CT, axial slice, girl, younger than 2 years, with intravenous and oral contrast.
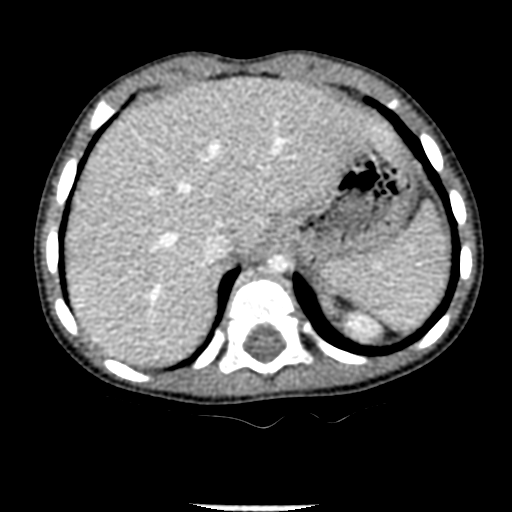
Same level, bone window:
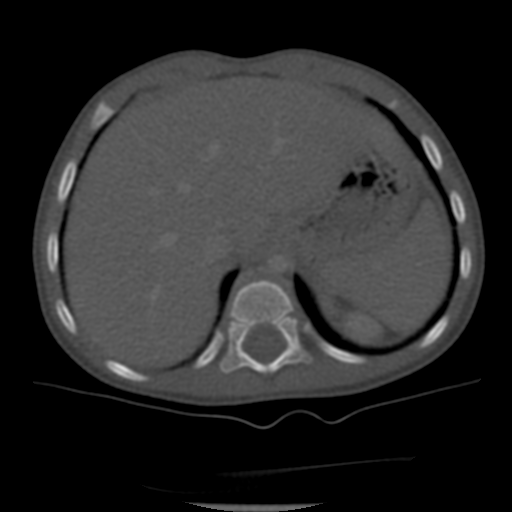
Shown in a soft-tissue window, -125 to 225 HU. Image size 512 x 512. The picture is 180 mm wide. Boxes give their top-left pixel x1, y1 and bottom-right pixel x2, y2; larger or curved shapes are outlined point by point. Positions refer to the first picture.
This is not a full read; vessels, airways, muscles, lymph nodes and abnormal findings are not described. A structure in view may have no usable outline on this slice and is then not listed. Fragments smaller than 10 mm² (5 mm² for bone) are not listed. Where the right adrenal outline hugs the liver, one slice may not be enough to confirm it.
On this slice:
| Label | Position |
|---|---|
| Liver | outline [240, 77, 297, 79, 338, 90, 381, 116, 405, 149, 400, 153, 386, 144, 363, 145, 343, 160, 328, 182, 289, 202, 255, 244, 220, 276, 211, 324, 193, 349, 159, 367, 143, 367, 123, 361, 99, 349, 87, 338, 70, 299, 64, 244, 76, 188, 85, 164, 111, 123, 133, 103, 172, 88] |
| Right lung | x1=220 y1=271 x2=236 y2=303 |
| Spinal canal | outline [259, 327, 272, 328, 276, 330, 281, 335, 283, 340, 281, 350, 275, 356, 269, 359, 260, 359, 254, 357, 247, 351, 244, 346, 244, 340, 247, 334, 252, 329] |
| Stomach | outline [364, 151, 391, 153, 409, 169, 416, 183, 415, 198, 409, 212, 396, 228, 369, 245, 325, 257, 310, 265, 303, 264, 293, 258, 288, 249, 287, 236, 291, 226, 346, 163] |
| Left lung | outline [296, 276, 298, 276, 306, 285, 323, 319, 344, 340, 361, 348, 387, 350, 377, 353, 351, 351, 339, 347, 325, 339, 318, 332, 298, 299, 294, 286, 294, 278]; outline [381, 108, 384, 108, 394, 114, 418, 140, 429, 165, 437, 176, 440, 189, 437, 187, 431, 178, 424, 164, 407, 143, 391, 120, 381, 111]; x1=431 y1=305 x2=444 y2=321 |
| Spleen | outline [427, 200, 435, 206, 449, 240, 446, 283, 432, 310, 412, 329, 399, 331, 331, 287, 324, 276, 324, 265, 331, 258, 369, 252, 388, 245, 404, 231] |
| Left kidney | outline [355, 312, 370, 316, 379, 323, 382, 329, 382, 334, 376, 341, 370, 343, 361, 343, 352, 339, 346, 334, 342, 326, 342, 320, 346, 315] |
| Bones | x1=46 y1=227 x2=57 y2=272; x1=55 y1=299 x2=76 y2=333; x1=56 y1=160 x2=75 y2=203; x1=91 y1=101 x2=113 y2=128; x1=105 y1=360 x2=147 y2=381; x1=195 y1=330 x2=224 y2=368; outline [258, 280, 275, 282, 288, 295, 293, 310, 287, 314, 297, 320, 295, 327, 299, 343, 311, 360, 285, 363, 273, 372, 259, 372, 243, 366, 225, 373, 220, 369, 220, 363, 228, 351, 230, 342, 228, 326, 232, 319, 229, 315, 231, 303, 241, 287] with a hole [264, 321, 274, 325, 287, 342, 287, 347, 267, 364, 252, 358, 241, 345, 250, 328]; x1=320 y1=342 x2=364 y2=364; x1=388 y1=100 x2=397 y2=107; x1=419 y1=316 x2=448 y2=347; x1=421 y1=134 x2=442 y2=170; x1=450 y1=190 x2=466 y2=223; x1=460 y1=246 x2=471 y2=278 |
| Skin surface | outline [284, 50, 329, 54, 383, 75, 420, 106, 447, 141, 473, 195, 482, 241, 480, 282, 464, 325, 439, 354, 422, 366, 376, 387, 344, 395, 202, 406, 133, 393, 98, 379, 68, 354, 51, 331, 42, 310, 35, 273, 34, 238, 38, 209, 49, 172, 68, 133, 101, 90, 152, 60, 179, 52, 253, 56] |